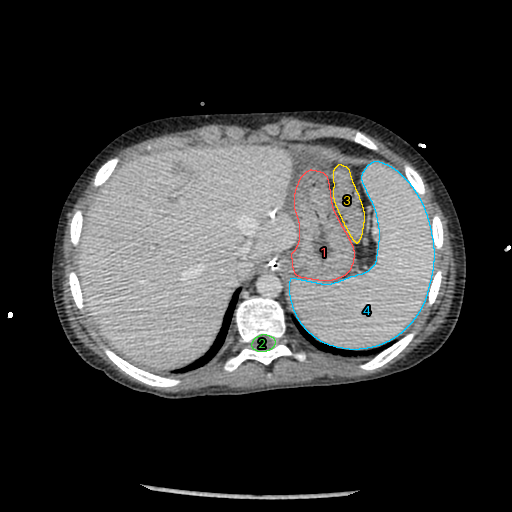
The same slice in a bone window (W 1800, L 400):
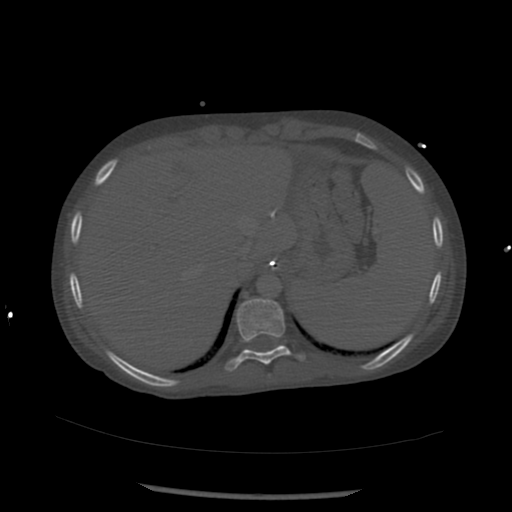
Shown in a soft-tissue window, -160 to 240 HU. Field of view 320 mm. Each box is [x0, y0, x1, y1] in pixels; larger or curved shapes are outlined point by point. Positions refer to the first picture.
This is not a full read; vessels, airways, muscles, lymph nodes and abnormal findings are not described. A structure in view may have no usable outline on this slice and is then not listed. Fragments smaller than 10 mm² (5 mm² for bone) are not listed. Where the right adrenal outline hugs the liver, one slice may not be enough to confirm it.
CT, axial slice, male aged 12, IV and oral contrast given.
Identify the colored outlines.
1: stomach
2: vertebral canal
3: large bowel
4: spleen
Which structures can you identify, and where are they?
[{"structure": "liver", "location": ["outline 224,145 267,145 290,156 292,172 284,207 295,225 296,241 263,257 232,290 215,336 199,357 171,369 140,365 118,352 100,335 86,308 77,263 84,217 104,183 129,161 165,150"]},
{"structure": "right lung", "location": ["outline 234,297 235,301 233,311 231,314 231,319 227,328 227,332 220,347 213,356 202,365 189,368 190,365 204,356 212,347 222,327 224,316"]},
{"structure": "vertebral canal", "location": ["[251, 334, 275, 351]"]},
{"structure": "esophagus", "location": ["[258, 254, 288, 273]"]},
{"structure": "spleen", "location": ["outline 373,161 397,170 420,198 433,239 433,270 420,311 401,333 372,347 336,347 320,341 300,323 290,300 289,281 296,278 330,284 361,274 375,263 378,223 361,180 362,172"]},
{"structure": "stomach", "location": ["outline 310,169 323,172 327,176 333,209 354,250 350,270 332,280 300,277 294,273 292,267 291,253 299,240 294,193 300,177"]},
{"structure": "left lung", "location": ["[319, 345, 334, 351]"]},
{"structure": "large bowel", "location": ["[333, 164, 364, 243]"]},
{"structure": "bone", "location": ["[69, 273, 82, 308]", "[70, 212, 82, 243]", "outline 115,159 117,161 112,172 101,184 96,185 94,182 99,170 106,163", "outline 106,351 112,352 138,369 162,378 176,380 177,383 171,386 156,386 145,383 121,369 110,359", "outline 279,345 285,346 290,351 290,354 279,355 273,358 267,364 257,359 247,358 243,360 234,369 230,371 226,369 227,363 230,360 237,357 244,349 264,352 271,350", "[237, 298, 284, 341]", "[355, 133, 375, 148]", "outline 410,334 412,334 412,337 407,345 390,360 379,367 373,369 364,369 362,367 384,350 386,350", "outline 407,167 413,170 420,177 424,186 423,193 418,192 410,183 406,175", "[428, 272, 441, 303]", "[432, 216, 443, 247]"]},
{"structure": "body surface (skin)", "location": ["outline 296,110 332,110 368,118 418,150 439,177 457,214 465,250 461,308 452,331 441,346 407,369 366,381 187,398 167,398 132,389 83,359 66,336 56,311 52,258 62,208 89,164 120,135 153,120 199,113"]}]